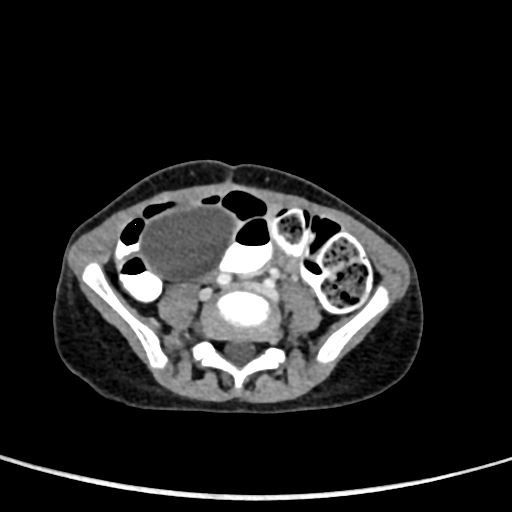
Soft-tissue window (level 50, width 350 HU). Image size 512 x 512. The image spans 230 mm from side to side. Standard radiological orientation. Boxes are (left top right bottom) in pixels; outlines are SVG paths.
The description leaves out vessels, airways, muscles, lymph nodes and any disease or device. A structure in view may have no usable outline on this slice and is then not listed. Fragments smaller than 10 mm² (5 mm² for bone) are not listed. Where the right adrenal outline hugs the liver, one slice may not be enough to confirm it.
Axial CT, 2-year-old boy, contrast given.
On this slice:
[{"structure": "large intestine", "location": ["outline M135 214H140L144 220L139 237V254L150 271L162 283L159 298L151 303L136 300L123 290L118 283L117 271L113 260V253L120 229Z", "outline M287 205L303 206L332 218L360 244L372 269L371 290L360 306L345 313L328 311L294 260L278 251L261 269L232 273L218 268L241 223Z"], "area": "23.8 cm²"},
{"structure": "urinary bladder", "location": ["outline M196 205L215 206L234 217L236 223L231 242L214 269L203 276L183 280L157 276L140 253V241L147 221Z"], "area": "11.3 cm²"},
{"structure": "small intestine", "location": ["outline M237 189L246 190L274 207L262 215L249 217L240 221L228 210L210 203H195L148 218L141 212L144 205L152 202L202 197Z", "(270 253 298 274)"], "area": "4.6 cm²"},
{"structure": "bones", "location": ["outline M91 264H95L99 267L109 288L127 311L155 335L159 347L166 359L163 365L156 367L150 362L140 339L128 322L84 280V272Z", "outline M204 342L210 344L215 352L222 359L238 370L243 369L249 363L260 357L271 348H275L281 351L283 354V359L274 367L260 369L248 374L238 385L233 375L228 371L219 367L205 365L196 358L194 355V349L197 345Z", "(218 292 267 325)", "outline M379 289H383L387 295V302L385 306L350 337L335 357L328 361H322L318 355L326 341L332 334L354 318L369 303Z"]},
{"structure": "skin surface", "location": ["outline M194 160L262 165L299 176L344 201L401 244L417 274L423 323L416 355L398 381L372 397L328 409L284 413L162 411L137 409L109 401L66 366L54 341L53 305L62 259L71 236L83 222L141 179L168 166Z"]}]